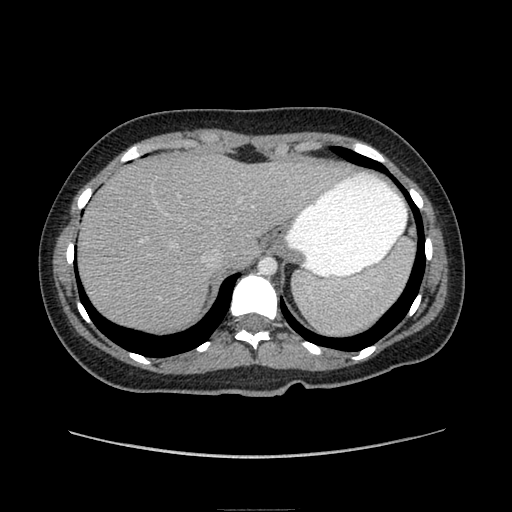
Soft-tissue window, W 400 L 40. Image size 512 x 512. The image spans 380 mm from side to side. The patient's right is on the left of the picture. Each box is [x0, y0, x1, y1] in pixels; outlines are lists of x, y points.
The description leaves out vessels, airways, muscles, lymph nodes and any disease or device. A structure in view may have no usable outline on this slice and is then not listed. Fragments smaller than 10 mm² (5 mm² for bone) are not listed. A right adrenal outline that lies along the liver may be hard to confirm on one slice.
CT, axial slice, 15-year-old girl, IV and oral contrast given.
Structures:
The spinal canal is at [244, 314, 264, 331]. The right lung is at outline 234,275 236,279 231,290 229,306 210,335 191,349 163,357 152,357 129,351 113,341 96,326 80,299 80,291 83,291 95,310 117,326 153,336 169,336 184,332 197,324 216,301 222,283 229,276. Left lung: outline 412,206 416,207 421,218 425,265 417,294 400,321 375,342 355,351 327,347 305,339 287,321 282,311 283,307 298,323 314,334 326,338 350,338 373,327 396,303 410,279 418,251 418,226; outline 337,146 351,150 356,154 359,154 366,158 370,158 378,162 385,169 381,171 373,167 359,165 357,163 349,161 333,150 333,148. The liver is at outline 184,151 208,152 245,164 301,155 360,167 319,191 287,223 266,231 259,246 263,253 224,277 207,311 196,322 170,333 150,332 116,323 94,306 82,282 78,264 82,222 94,198 117,172 148,156. Spleen at outline 410,232 415,246 407,279 396,297 369,327 348,335 330,335 318,330 307,319 292,295 290,279 294,271 302,269 313,278 324,280 363,274 380,263 400,238. Stomach: outline 365,170 386,176 405,200 408,218 402,232 377,262 359,272 340,277 312,273 303,266 306,255 288,244 288,230 302,209 314,199 341,180. Bones at [66, 244, 73, 263]; [77, 188, 91, 207]; [78, 304, 89, 321]; [122, 146, 138, 161]; [130, 353, 149, 364]; [197, 342, 209, 351]; [231, 275, 276, 319]; outline 242,330 252,335 261,331 266,332 269,339 259,340 256,346 254,347 249,342 237,339 235,337; [304, 342, 320, 354]; [353, 346, 374, 359]; outline 356,144 361,144 373,149 383,158 383,160 381,161 358,152 355,149; [410, 189, 423, 207]; [410, 296, 420, 314]; [425, 239, 432, 259]. Skin surface: outline 293,106 341,108 365,114 403,138 437,178 455,215 465,270 461,309 444,345 426,359 368,379 326,388 294,385 282,393 265,397 235,393 142,393 114,387 89,373 68,352 54,331 44,306 38,273 40,240 46,219 60,189 80,159 108,132 147,114 194,108 254,110.